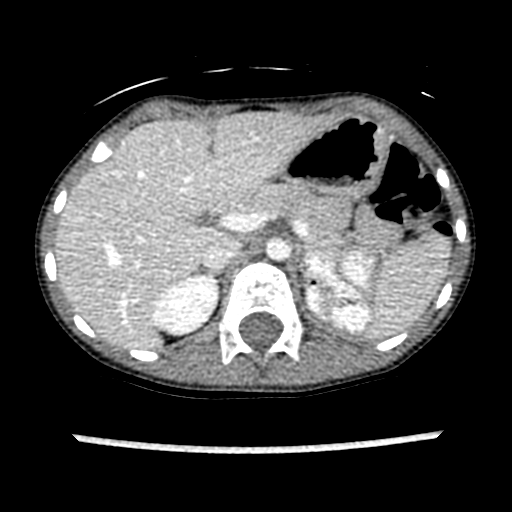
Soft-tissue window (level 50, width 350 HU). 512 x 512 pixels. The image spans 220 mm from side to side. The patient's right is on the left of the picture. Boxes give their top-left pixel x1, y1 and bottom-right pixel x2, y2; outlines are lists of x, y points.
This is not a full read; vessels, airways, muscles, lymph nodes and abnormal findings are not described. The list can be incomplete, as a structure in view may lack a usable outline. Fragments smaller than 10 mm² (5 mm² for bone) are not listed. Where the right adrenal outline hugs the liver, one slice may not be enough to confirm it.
Transverse CT slice, female, 4 years old, IV and oral contrast given.
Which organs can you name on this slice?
Spinal canal, liver, spleen, stomach, pancreas, small intestine, large intestine and right kidney.
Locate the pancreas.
Outline [269, 185, 297, 188, 316, 195, 341, 195, 348, 199, 353, 206, 351, 218, 344, 229, 328, 230, 285, 209, 259, 209, 254, 204, 255, 199].
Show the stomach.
Outline [360, 114, 377, 120, 386, 133, 381, 166, 371, 183, 359, 188, 328, 187, 296, 180, 286, 172, 292, 159, 313, 140, 343, 119].
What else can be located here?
- Spinal canal: x1=240 y1=312 x2=281 y2=349
- Liver: outline [337, 108, 341, 110, 340, 116, 308, 139, 265, 181, 246, 206, 227, 211, 215, 222, 217, 230, 241, 240, 235, 254, 216, 269, 190, 273, 161, 290, 153, 309, 153, 323, 163, 339, 160, 347, 126, 348, 113, 344, 90, 325, 67, 298, 55, 267, 55, 245, 64, 208, 83, 176, 107, 161, 132, 130, 167, 120, 206, 119, 248, 112, 310, 114]
- Spleen: outline [426, 230, 437, 231, 451, 241, 445, 276, 431, 302, 412, 324, 394, 335, 374, 340, 368, 336, 366, 328, 374, 316, 384, 262, 389, 255, 418, 239]
- Small intestine: outline [309, 230, 348, 240, 376, 257, 376, 287, 369, 323, 364, 329, 352, 332, 330, 327, 316, 318, 306, 306, 302, 288, 302, 238]
- Large intestine: outline [393, 138, 413, 147, 430, 167, 451, 212, 452, 237, 436, 228, 428, 228, 390, 251, 373, 250, 357, 238, 358, 206, 379, 181]
- Right kidney: outline [193, 274, 210, 275, 218, 285, 219, 298, 212, 313, 199, 327, 187, 333, 173, 334, 159, 329, 155, 323, 155, 309, 160, 295, 169, 285]
- Bones: x1=44 y1=252 x2=56 y2=280; x1=54 y1=191 x2=66 y2=212; x1=74 y1=315 x2=94 y2=336; x1=92 y1=142 x2=111 y2=162; x1=130 y1=349 x2=157 y2=361; outline [257, 263, 275, 267, 284, 274, 288, 283, 301, 327, 297, 359, 283, 350, 269, 351, 280, 337, 284, 325, 275, 314, 257, 310, 245, 315, 238, 325, 240, 337, 251, 351, 239, 351, 224, 363, 220, 342, 222, 332, 219, 328, 231, 289, 238, 274, 249, 265]; x1=377 y1=333 x2=406 y2=350; x1=436 y1=283 x2=451 y2=307; x1=437 y1=169 x2=448 y2=187; x1=455 y1=219 x2=465 y2=241
- Skin surface: outline [333, 91, 365, 92, 404, 110, 444, 153, 467, 195, 475, 234, 469, 281, 452, 315, 421, 349, 390, 371, 334, 387, 301, 393, 220, 393, 165, 387, 126, 375, 103, 365, 73, 341, 52, 315, 38, 282, 34, 251, 36, 225, 44, 199, 57, 176, 105, 122, 130, 103, 155, 94, 248, 98]